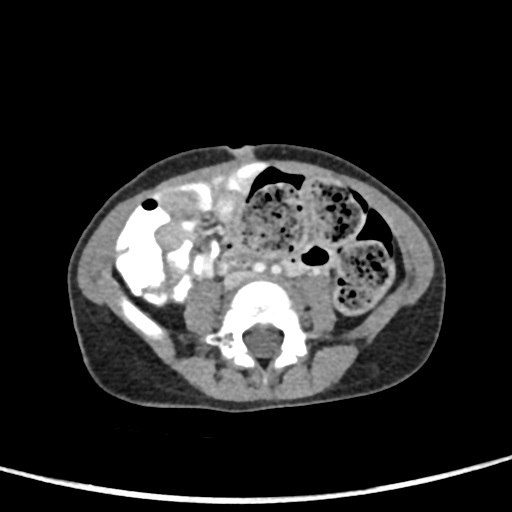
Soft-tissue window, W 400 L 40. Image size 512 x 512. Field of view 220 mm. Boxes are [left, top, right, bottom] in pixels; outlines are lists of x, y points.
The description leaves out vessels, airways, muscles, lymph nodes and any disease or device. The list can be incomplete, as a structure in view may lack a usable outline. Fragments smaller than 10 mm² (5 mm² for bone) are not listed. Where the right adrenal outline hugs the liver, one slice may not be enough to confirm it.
Axial CT, male, 3 years old, contrast given.
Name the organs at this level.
Small intestine and large intestine.
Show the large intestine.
Outline 150,196 159,199 170,218 155,234 163,255 164,282 169,294 162,306 134,295 119,273 114,260 116,243 125,223 137,205; [216, 257, 252, 275]; outline 270,164 290,172 324,175 346,182 363,194 390,223 395,234 395,273 389,289 371,309 361,315 347,315 335,308 333,294 337,258 328,246 316,239 309,239 279,259 221,255 222,240 234,220 244,191 258,171.
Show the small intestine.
Outline 255,161 267,163 246,184 229,226 226,227 212,213 202,215 198,221 197,231 202,238 212,236 218,240 213,277 194,285 183,305 170,302 165,255 157,234 172,219 162,200 154,193; outline 309,241 319,242 328,248 335,257 335,266 333,268 311,268 297,276 287,276 281,264 282,260 300,250.
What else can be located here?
- Skeleton: outline 124,300 130,303 152,321 160,329 161,333 156,337 153,335 149,335 131,321 124,313 122,305 122,302; outline 259,281 278,284 287,295 289,308 296,315 299,328 312,334 303,342 306,352 297,355 293,363 276,367 275,362 282,353 284,332 271,322 256,322 241,334 246,347 245,353 253,361 252,366 237,364 233,357 225,356 218,345 210,345 205,341 207,335 218,332 222,327 238,291 251,282
- Outer skin contour: outline 256,144 304,146 338,156 384,184 417,213 437,244 445,276 441,326 431,352 416,371 393,386 358,397 310,405 225,412 148,407 114,397 101,388 88,372 74,330 67,276 80,236 101,206 152,164 195,148